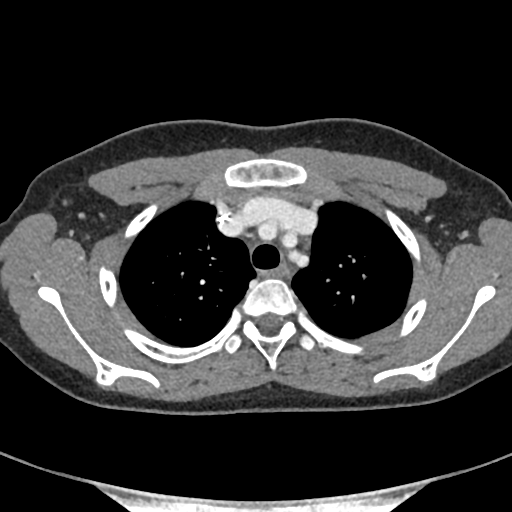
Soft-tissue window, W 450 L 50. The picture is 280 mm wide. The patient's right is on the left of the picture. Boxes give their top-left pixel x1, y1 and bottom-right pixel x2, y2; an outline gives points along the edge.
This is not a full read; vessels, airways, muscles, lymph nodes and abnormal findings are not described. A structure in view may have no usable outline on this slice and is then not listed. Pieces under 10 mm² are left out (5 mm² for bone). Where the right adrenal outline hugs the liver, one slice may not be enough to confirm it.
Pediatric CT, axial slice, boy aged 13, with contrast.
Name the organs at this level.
Right lung, spinal canal, esophagus and left lung.
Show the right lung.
Outline [189, 202, 208, 204, 215, 209, 215, 229, 222, 236, 235, 238, 245, 245, 246, 260, 254, 275, 248, 281, 243, 296, 231, 308, 223, 326, 212, 337, 196, 345, 177, 345, 153, 333, 136, 316, 124, 298, 120, 273, 140, 233, 159, 216].
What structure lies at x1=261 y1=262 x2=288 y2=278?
Esophagus.
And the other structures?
- Spinal canal: outline [265, 312, 274, 312, 279, 316, 281, 320, 279, 330, 274, 334, 263, 333, 258, 328, 257, 319, 261, 314]
- Left lung: outline [333, 202, 360, 208, 379, 219, 403, 245, 411, 262, 411, 283, 401, 312, 387, 325, 357, 337, 343, 337, 322, 328, 292, 287, 296, 274, 310, 264, 312, 237, 320, 220, 318, 212]
- Bones: outline [43, 286, 53, 288, 58, 293, 64, 313, 70, 324, 96, 354, 117, 365, 148, 372, 159, 382, 159, 385, 156, 387, 147, 380, 139, 377, 123, 375, 117, 377, 109, 385, 99, 383, 96, 379, 98, 372, 97, 368, 91, 356, 73, 334, 58, 309, 53, 304, 40, 297, 38, 290]; outline [101, 268, 110, 271, 113, 274, 116, 282, 115, 298, 112, 305, 109, 305, 106, 302, 101, 291, 99, 282, 99, 273]; outline [152, 205, 156, 207, 152, 217, 136, 233, 126, 236, 126, 230, 130, 223, 139, 214]; outline [235, 310, 239, 313, 240, 318, 235, 329, 229, 336, 237, 336, 240, 342, 236, 349, 231, 353, 226, 349, 226, 343, 224, 342, 218, 350, 191, 361, 169, 363, 155, 359, 141, 351, 125, 333, 125, 330, 131, 330, 159, 344, 173, 348, 194, 348, 208, 342, 216, 336, 229, 322]; outline [256, 159, 280, 160, 301, 166, 306, 173, 306, 178, 302, 183, 293, 183, 284, 186, 257, 185, 245, 187, 230, 186, 227, 184, 225, 173, 230, 166]; outline [266, 280, 279, 280, 287, 287, 292, 294, 292, 299, 296, 307, 295, 310, 283, 315, 272, 311, 266, 311, 259, 315, 252, 315, 245, 312, 243, 306, 253, 287, 256, 284]; outline [247, 321, 250, 321, 258, 332, 266, 338, 277, 336, 287, 322, 291, 322, 293, 324, 295, 331, 286, 340, 275, 357, 274, 368, 270, 366, 268, 359, 244, 333, 244, 324]; outline [300, 312, 310, 322, 326, 334, 343, 342, 358, 346, 361, 349, 356, 353, 347, 353, 334, 349, 327, 345, 325, 346, 321, 342, 319, 342, 301, 324, 299, 321]; x1=302 y1=337 x2=313 y2=349; outline [486, 285, 492, 286, 495, 290, 495, 293, 476, 310, 465, 329, 440, 358, 435, 369, 435, 375, 431, 379, 424, 381, 413, 374, 404, 373, 385, 377, 377, 382, 374, 381, 374, 377, 380, 372, 418, 364, 429, 359, 440, 351, 466, 322, 474, 304, 478, 290]; outline [387, 211, 394, 214, 413, 234, 418, 245, 419, 259, 415, 257, 394, 231, 388, 219, 386, 213]; outline [420, 300, 424, 300, 426, 303, 424, 312, 420, 320, 411, 331, 405, 335, 402, 335, 401, 331, 406, 314]
- Skin surface: outline [338, 116, 369, 120, 410, 134, 486, 176, 510, 194, 509, 369, 447, 399, 412, 407, 369, 411, 162, 415, 107, 409, 75, 399, 45, 381, 1, 347, 0, 222, 16, 207, 43, 170, 113, 136, 157, 122, 201, 118, 267, 127]